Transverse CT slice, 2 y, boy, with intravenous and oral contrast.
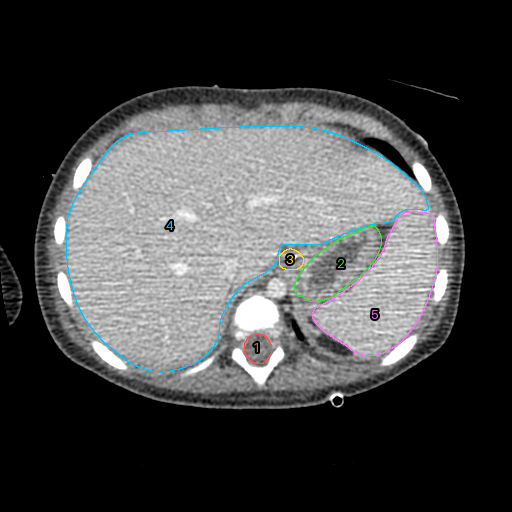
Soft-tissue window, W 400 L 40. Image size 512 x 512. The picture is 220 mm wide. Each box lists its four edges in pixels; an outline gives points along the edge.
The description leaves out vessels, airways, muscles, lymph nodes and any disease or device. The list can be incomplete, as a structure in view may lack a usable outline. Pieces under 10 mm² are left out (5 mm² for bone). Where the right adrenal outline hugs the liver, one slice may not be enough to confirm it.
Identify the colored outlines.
1: vertebral canal
2: stomach
3: esophagus
4: liver
5: spleen
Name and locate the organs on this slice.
[{"structure": "vertebral canal", "location": ["left=244, top=333, right=271, bottom=363"]},
{"structure": "left lung", "location": ["outline (374, 141) (385, 143) (391, 147) (398, 154) (405, 167) (402, 167) (381, 151) (374, 144)"]},
{"structure": "esophagus", "location": ["left=279, top=248, right=303, bottom=269"]},
{"structure": "liver", "location": ["outline (240, 126) (303, 126) (343, 136) (377, 153) (402, 171) (421, 189) (428, 209) (406, 209) (391, 221) (367, 225) (318, 245) (283, 244) (274, 265) (234, 294) (221, 316) (217, 341) (204, 357) (191, 365) (163, 372) (133, 365) (100, 339) (77, 305) (66, 259) (66, 224) (72, 203) (107, 150) (128, 134)"]},
{"structure": "spleen", "location": ["outline (410, 211) (426, 212) (434, 219) (437, 268) (429, 297) (419, 319) (397, 345) (376, 355) (356, 353) (323, 331) (314, 322) (312, 312) (358, 280) (372, 266) (397, 218)"]},
{"structure": "stomach", "location": ["outline (368, 226) (375, 226) (378, 229) (381, 245) (373, 262) (359, 277) (324, 300) (309, 301) (296, 295) (294, 291) (296, 278) (316, 254) (343, 236)"]},
{"structure": "left adrenal", "location": ["outline (294, 298) (298, 298) (299, 303) (304, 312) (306, 321) (313, 325) (319, 331) (320, 333) (318, 335) (314, 334) (301, 319) (294, 304)"]},
{"structure": "bone", "location": ["left=54, top=217, right=65, bottom=243", "left=57, top=272, right=71, bottom=304", "left=73, top=159, right=91, bottom=188", "left=93, top=341, right=125, bottom=369", "left=187, top=358, right=211, bottom=373", "outline (278, 347) (281, 348) (283, 356) (272, 368) (262, 383) (258, 383) (232, 357) (233, 351) (236, 348) (238, 348) (241, 350) (249, 365) (254, 367) (264, 367) (268, 364) (271, 355)", "left=235, top=296, right=278, bottom=330", "left=382, top=336, right=416, bottom=365", "left=413, top=163, right=431, bottom=190", "left=433, top=270, right=447, bottom=301", "left=435, top=215, right=448, bottom=243"]},
{"structure": "body surface (skin)", "location": ["outline (182, 86) (336, 90) (385, 108) (422, 138) (451, 186) (464, 235) (464, 266) (456, 315) (447, 337) (433, 353) (377, 387) (326, 403) (283, 409) (216, 409) (177, 405) (133, 393) (80, 366) (59, 348) (32, 302) (25, 300) (12, 305) (1, 298) (1, 293) (13, 298) (20, 291) (1, 263) (1, 254) (22, 276) (29, 271) (44, 197) (60, 163) (79, 137) (108, 111) (134, 97)"]}]